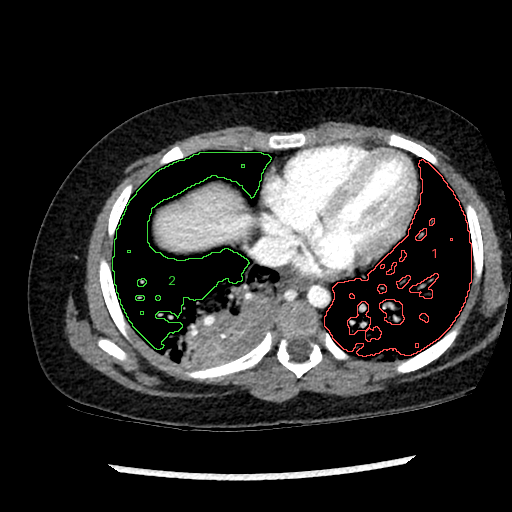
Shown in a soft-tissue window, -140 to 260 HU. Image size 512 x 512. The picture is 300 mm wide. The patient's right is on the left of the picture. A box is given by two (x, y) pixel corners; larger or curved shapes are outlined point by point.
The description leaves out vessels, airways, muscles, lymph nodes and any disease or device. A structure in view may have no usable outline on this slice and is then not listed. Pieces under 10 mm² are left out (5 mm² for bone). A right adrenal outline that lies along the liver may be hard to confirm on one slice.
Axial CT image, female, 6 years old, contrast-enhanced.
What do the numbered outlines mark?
1: left lung
2: right lung
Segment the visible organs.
Right lung: outline (199, 152) (261, 152) (271, 159) (251, 198) (235, 181) (212, 175) (164, 199) (151, 209) (147, 241) (156, 252) (177, 260) (201, 258) (228, 248) (249, 263) (241, 274) (241, 281) (232, 283) (226, 278) (202, 299) (184, 297) (177, 318) (169, 311) (159, 311) (155, 315) (157, 318) (180, 322) (182, 327) (170, 332) (161, 342) (163, 347) (156, 349) (132, 326) (118, 298) (112, 270) (116, 229) (129, 200) (156, 171). Liver at outline (213, 182) (230, 187) (240, 196) (253, 221) (250, 231) (240, 239) (193, 251) (171, 252) (161, 247) (153, 231) (156, 212). Heart at outline (343, 142) (391, 147) (411, 160) (417, 176) (418, 193) (399, 236) (368, 267) (334, 279) (313, 279) (283, 264) (265, 264) (257, 260) (249, 251) (249, 244) (256, 228) (262, 184) (270, 166) (282, 156) (294, 152). Spinal canal: outline (296, 337) (305, 338) (312, 345) (312, 351) (309, 357) (304, 361) (293, 361) (286, 351) (286, 343) (288, 340). The esophagus is at (287, 276)-(306, 289). Left lung at outline (421, 159) (442, 176) (465, 215) (471, 243) (469, 290) (450, 327) (420, 351) (404, 355) (390, 348) (374, 355) (358, 355) (356, 351) (362, 343) (347, 351) (324, 326) (324, 316) (334, 298) (332, 287) (337, 282) (355, 278) (366, 280) (367, 274) (408, 234) (420, 203) (422, 180) (418, 163) with a hole (424, 228) (426, 234) (417, 240) (415, 237) with a hole (435, 273) (438, 276) (428, 287) (432, 291) (430, 298) (409, 290) with a hole (407, 275) (410, 278) (399, 288) (396, 282) with a hole (386, 299) (402, 305) (404, 318) (399, 324) (384, 319) (386, 313) (379, 304) with a hole (362, 301) (368, 305) (365, 314) (370, 318) (369, 326) (350, 334) (347, 321) (358, 315) (357, 306) with a hole (376, 326) (380, 336) (368, 341) (365, 332). The bones are at (98, 340)-(125, 359); outline (103, 261) (107, 264) (111, 274) (113, 288) (124, 322) (125, 334) (119, 329) (113, 320) (101, 291) (99, 271) (100, 265); outline (128, 186) (131, 187) (129, 196) (115, 228) (113, 232) (110, 234) (108, 231) (108, 220) (110, 212) (120, 194); (162, 147)-(183, 162); outline (268, 332) (271, 336) (270, 347) (262, 357) (253, 365) (221, 376) (200, 378) (193, 377) (190, 375) (193, 372) (220, 366) (244, 356) (257, 347) (263, 341); outline (293, 134) (302, 134) (305, 138) (304, 142) (301, 145) (288, 147) (272, 147) (269, 144) (270, 138) (272, 136) (291, 136); outline (282, 340) (286, 342) (285, 350) (289, 356) (288, 361) (290, 363) (303, 364) (308, 362) (310, 360) (310, 355) (313, 351) (313, 347) (315, 345) (320, 350) (322, 356) (321, 360) (298, 377) (278, 359) (277, 353) (279, 350) (279, 345); (325, 334)-(345, 358); outline (392, 135) (398, 136) (420, 145) (435, 158) (435, 162) (433, 163) (402, 147) (391, 145) (389, 142) (390, 137); outline (454, 331) (456, 333) (452, 342) (435, 359) (411, 371) (402, 372) (398, 370) (398, 367) (400, 365) (428, 349); outline (469, 206) (474, 210) (477, 216) (482, 239) (483, 261) (479, 274) (477, 273) (476, 269) (476, 263) (474, 259) (472, 246) (472, 237) (468, 222) (467, 211). Skin surface at outline (334, 86) (386, 88) (432, 100) (466, 119) (487, 148) (510, 214) (510, 299) (492, 351) (473, 387) (455, 399) (400, 413) (314, 425) (214, 429) (140, 423) (81, 405) (59, 391) (44, 373) (34, 347) (28, 315) (28, 276) (40, 226) (55, 194) (76, 164) (118, 125) (161, 104) (211, 94).